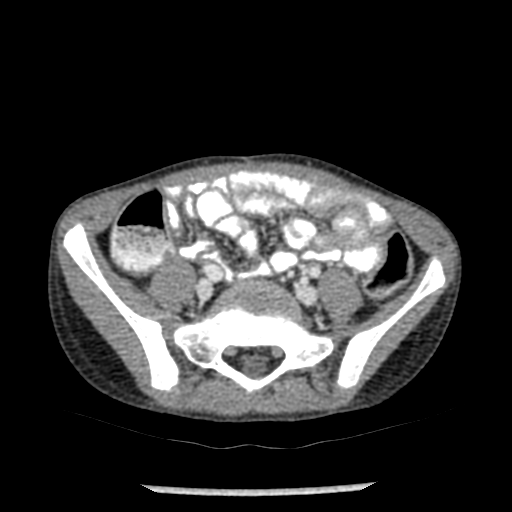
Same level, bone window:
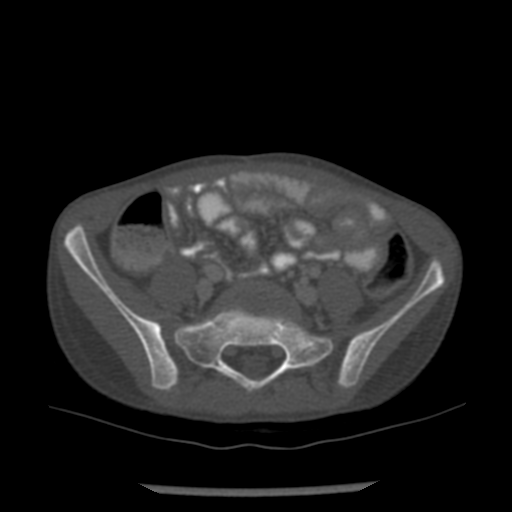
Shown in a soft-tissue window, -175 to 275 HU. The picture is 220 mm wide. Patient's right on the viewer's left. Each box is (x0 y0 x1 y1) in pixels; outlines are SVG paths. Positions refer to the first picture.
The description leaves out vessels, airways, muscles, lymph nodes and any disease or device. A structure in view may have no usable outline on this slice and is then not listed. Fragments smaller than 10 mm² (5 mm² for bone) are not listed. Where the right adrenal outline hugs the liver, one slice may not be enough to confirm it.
Axial CT, boy, 5 years old, IV and oral contrast given.
On this slice:
Small intestine: outline M237 170L268 171L364 194L384 206L394 216L396 224L384 229L377 262L364 274L356 273L339 261H300L279 275L246 277L226 285L225 272L216 262L185 260L179 256L172 239L164 187L214 179Z; about 34.6 cm² on this slice. The large intestine is at outline M149 185L163 188L167 230L172 250L150 275L141 277L120 271L114 266L109 244L112 223L118 210L130 196Z; outline M393 227L400 229L407 236L412 258V271L408 282L402 288L385 299L375 300L368 297L363 292L362 287L368 276L380 263L388 232Z; about 12.1 cm² on this slice. Skeleton at outline M78 223L83 227L89 248L102 276L114 293L136 314L156 321L161 326L165 346L178 370L177 382L169 390L152 386L149 363L133 328L64 246L66 233Z; outline M237 307L255 316L289 318L310 335L329 338L333 347L312 366L286 370L265 385L248 391L214 368L203 369L188 361L174 340V332L181 326L199 323L224 309Z with a hole M228 345H276L285 352V359L269 375L254 380L221 359V352Z; outline M434 258L439 261L442 267L445 279L443 285L416 302L386 330L372 348L354 385L349 387L339 385L337 381L339 372L350 340L356 334L381 324L396 313L418 288Z. Outer skin contour at outline M281 153L317 158L351 171L426 208L452 233L461 259L459 292L448 327L425 366L400 391L371 407L282 422L226 423L155 413L121 403L90 385L64 353L52 324L48 303L50 243L55 225L66 208L90 192L177 162L207 156Z.